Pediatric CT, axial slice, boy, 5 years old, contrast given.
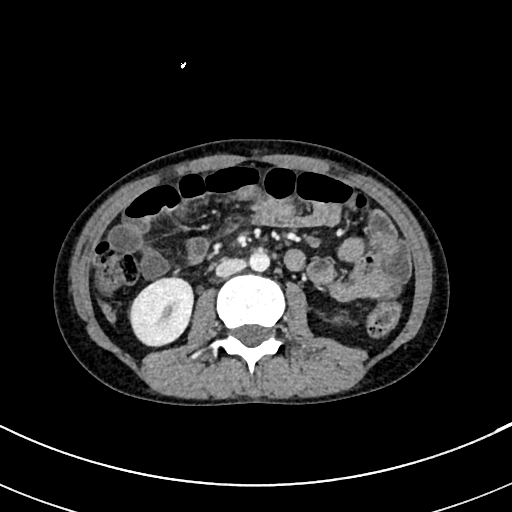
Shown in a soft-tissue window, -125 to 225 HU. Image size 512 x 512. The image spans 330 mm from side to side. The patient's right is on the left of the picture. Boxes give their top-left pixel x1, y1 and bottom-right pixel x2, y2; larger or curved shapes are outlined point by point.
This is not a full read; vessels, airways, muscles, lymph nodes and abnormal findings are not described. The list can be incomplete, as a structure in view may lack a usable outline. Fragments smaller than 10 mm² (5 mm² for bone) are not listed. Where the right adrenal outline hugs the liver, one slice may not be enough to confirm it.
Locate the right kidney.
Outline [168, 277, 182, 279, 191, 287, 193, 293, 191, 312, 185, 327, 175, 339, 163, 345, 148, 345, 137, 337, 132, 328, 131, 308, 135, 298, 143, 289, 157, 280].
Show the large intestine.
Outline [103, 239, 107, 240, 119, 255, 126, 252, 132, 253, 136, 258, 139, 268, 139, 277, 132, 285, 122, 285, 109, 296, 102, 295, 97, 289, 95, 284, 95, 270, 92, 263, 94, 247]; x1=101 y1=303 x2=115 y2=323; outline [387, 300, 396, 300, 401, 304, 399, 318, 394, 327, 387, 334, 377, 338, 371, 337, 366, 329, 366, 317, 369, 312, 379, 302].
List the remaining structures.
- Small intestine: outline [225, 166, 244, 166, 261, 171, 288, 167, 298, 172, 320, 172, 347, 182, 367, 198, 368, 206, 364, 210, 345, 206, 341, 221, 333, 226, 280, 227, 251, 224, 249, 200, 223, 194, 200, 197, 189, 204, 183, 217, 166, 212, 150, 219, 150, 228, 142, 235, 142, 242, 163, 255, 170, 269, 163, 275, 145, 279, 140, 266, 141, 251, 118, 251, 108, 238, 124, 209, 138, 194, 152, 186, 175, 184, 185, 174, 202, 175]; outline [373, 209, 381, 210, 389, 218, 397, 234, 406, 243, 411, 257, 409, 279, 401, 286, 397, 296, 339, 301, 327, 288, 312, 282, 304, 269, 294, 271, 285, 265, 284, 254, 297, 249, 304, 253, 307, 263, 318, 258, 329, 261, 336, 278, 343, 280, 354, 264, 343, 261, 336, 252, 347, 239, 359, 237, 368, 240, 368, 222]
- Left kidney: x1=332 y1=315 x2=343 y2=324
- Bones: outline [230, 336, 237, 339, 246, 347, 249, 348, 254, 348, 272, 337, 276, 341, 280, 342, 280, 344, 273, 354, 264, 354, 258, 359, 254, 363, 253, 370, 250, 371, 248, 363, 239, 354, 229, 354, 221, 345, 219, 345, 215, 349, 213, 347, 212, 344, 216, 341, 227, 339]; outline [241, 276, 256, 276, 270, 280, 278, 286, 283, 296, 284, 306, 281, 315, 273, 325, 263, 326, 258, 323, 244, 323, 229, 328, 219, 316, 217, 302, 220, 290, 228, 281]
- Skin surface: outline [237, 138, 297, 140, 339, 150, 386, 177, 427, 218, 441, 244, 447, 265, 447, 315, 430, 352, 402, 378, 367, 393, 320, 403, 176, 405, 121, 393, 97, 379, 73, 355, 56, 320, 53, 286, 60, 248, 78, 216, 110, 185, 151, 160, 191, 146]